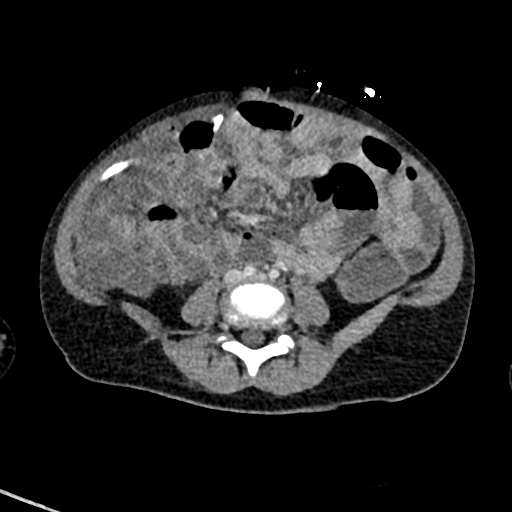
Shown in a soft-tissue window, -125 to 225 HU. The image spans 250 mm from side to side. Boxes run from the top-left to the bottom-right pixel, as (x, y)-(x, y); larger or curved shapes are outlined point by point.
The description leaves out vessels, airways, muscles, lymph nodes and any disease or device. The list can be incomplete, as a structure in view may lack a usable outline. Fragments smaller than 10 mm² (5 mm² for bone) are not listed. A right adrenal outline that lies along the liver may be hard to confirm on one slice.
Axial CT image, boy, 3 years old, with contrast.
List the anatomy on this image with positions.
Large intestine: outline (175, 122) (182, 125) (175, 136) (179, 153) (156, 169) (153, 181) (159, 197) (143, 204) (137, 213) (135, 247) (155, 269) (153, 288) (146, 297) (119, 288) (98, 289) (83, 279) (74, 259) (74, 226) (80, 209) (96, 181) (119, 157); outline (373, 242) (386, 244) (397, 253) (407, 268) (407, 278) (400, 286) (372, 300) (365, 302) (349, 301) (338, 288) (337, 274) (356, 252); 30.9 cm²
Small intestine: outline (245, 98) (272, 100) (364, 130) (400, 150) (415, 168) (437, 209) (439, 242) (430, 263) (412, 273) (389, 243) (372, 234) (322, 280) (295, 273) (278, 259) (258, 266) (238, 264) (219, 275) (203, 275) (185, 283) (159, 282) (153, 261) (137, 246) (140, 209) (156, 202) (162, 195) (154, 176) (159, 168) (181, 154) (178, 134) (185, 122) (191, 118) (222, 114); 94.8 cm²
Bones: (217, 337)-(225, 341); outline (281, 336) (289, 337) (292, 341) (292, 345) (285, 352) (272, 355) (265, 359) (258, 366) (254, 374) (251, 374) (248, 371) (245, 362) (238, 355) (225, 349) (223, 346) (225, 342) (237, 342) (247, 348) (256, 350) (276, 342); (231, 284)-(283, 317)
Skin surface: outline (1, 322) (11, 331) (15, 344) (15, 349) (11, 362) (9, 366) (1, 373) (1, 369) (6, 364) (12, 348) (8, 333) (1, 326); outline (210, 86) (235, 92) (246, 86) (272, 92) (298, 87) (311, 94) (340, 98) (403, 137) (443, 175) (469, 226) (475, 256) (475, 281) (461, 350) (449, 372) (438, 383) (398, 401) (371, 401) (312, 413) (258, 415) (209, 409) (138, 389) (100, 383) (80, 375) (68, 364) (44, 320) (38, 283) (44, 234) (60, 197) (85, 163) (137, 118) (165, 102)